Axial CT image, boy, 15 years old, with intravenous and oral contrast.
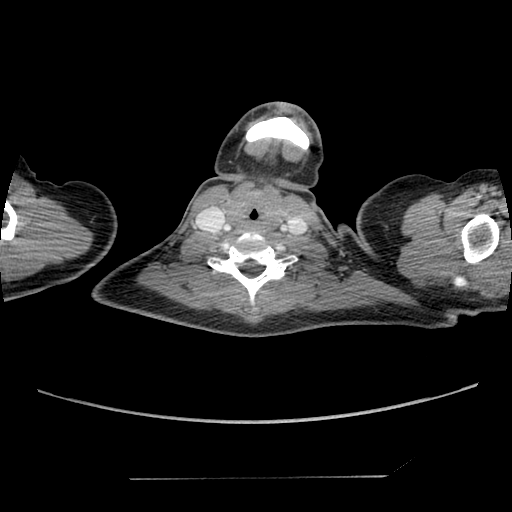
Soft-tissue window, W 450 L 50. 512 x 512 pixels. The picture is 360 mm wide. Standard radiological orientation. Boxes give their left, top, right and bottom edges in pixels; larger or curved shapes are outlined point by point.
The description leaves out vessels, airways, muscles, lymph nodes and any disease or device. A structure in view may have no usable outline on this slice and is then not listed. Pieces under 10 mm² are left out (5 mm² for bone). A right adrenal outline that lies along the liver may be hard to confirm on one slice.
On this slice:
Vertebral canal at outline (246, 261) (259, 262) (263, 264) (264, 269) (257, 277) (253, 279) (247, 278) (240, 272) (238, 268) (238, 266) (241, 263). The bone is at outline (7, 201) (17, 216) (17, 223) (14, 230) (14, 235) (11, 239) (5, 239) (2, 237) (1, 213) (5, 210); outline (232, 246) (235, 246) (240, 251) (248, 250) (251, 252) (259, 252) (269, 246) (274, 251) (274, 259) (278, 260) (282, 264) (285, 264) (283, 275) (277, 279) (270, 279) (262, 284) (252, 298) (247, 288) (236, 279) (232, 273) (215, 270) (208, 263) (219, 264) (221, 261) (227, 260) (230, 256) (229, 249) with a hole (249, 257) (266, 266) (266, 269) (255, 278) (248, 278) (237, 269) (237, 266); left=238, top=232, right=261, bottom=241; outline (274, 117) (289, 118) (308, 137) (308, 146) (304, 149) (295, 145) (289, 140) (272, 137) (267, 139) (261, 138) (252, 142) (250, 142) (246, 138) (247, 131) (255, 123); left=456, top=278, right=464, bottom=285; outline (479, 214) (488, 215) (497, 224) (499, 232) (498, 243) (489, 255) (477, 262) (469, 262) (464, 256) (461, 231) (469, 221). Body surface (skin): outline (23, 165) (49, 182) (81, 181) (99, 189) (115, 212) (116, 232) (106, 255) (87, 272) (23, 297) (8, 297) (1, 291) (0, 216) (14, 174); outline (269, 102) (298, 106) (315, 123) (321, 138) (322, 160) (314, 194) (322, 211) (336, 224) (349, 224) (372, 194) (402, 176) (417, 174) (453, 180) (472, 170) (492, 171) (499, 180) (510, 215) (511, 277) (506, 303) (494, 311) (463, 317) (440, 328) (331, 325) (263, 337) (215, 333) (101, 303) (94, 295) (100, 279) (173, 231) (197, 189) (211, 175) (220, 146) (229, 131) (248, 111).